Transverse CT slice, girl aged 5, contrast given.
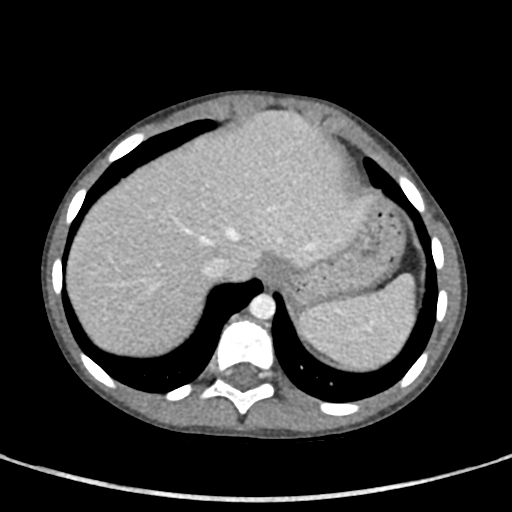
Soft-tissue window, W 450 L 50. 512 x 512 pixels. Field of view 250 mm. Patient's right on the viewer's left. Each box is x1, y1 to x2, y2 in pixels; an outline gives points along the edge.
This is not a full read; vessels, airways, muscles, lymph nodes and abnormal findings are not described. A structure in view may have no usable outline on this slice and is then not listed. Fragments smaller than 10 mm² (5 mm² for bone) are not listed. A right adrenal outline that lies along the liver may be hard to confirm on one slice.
On this slice:
The right lung is at outline [252, 280, 260, 282, 261, 290, 223, 322, 205, 366, 190, 381, 168, 391, 145, 391, 113, 377, 80, 346, 66, 315, 66, 300, 85, 337, 101, 352, 118, 358, 153, 360, 176, 351, 193, 336, 204, 316, 208, 297, 215, 288, 225, 284, 245, 284]; outline [199, 120, 211, 121, 213, 126, 137, 165, 126, 175, 121, 175, 110, 187, 95, 198, 83, 214, 71, 236, 72, 226, 86, 199, 86, 195, 117, 160, 123, 158, 143, 142, 159, 134]. Liver: outline [270, 110, 294, 112, 321, 134, 331, 149, 335, 176, 347, 197, 376, 196, 356, 234, 342, 249, 306, 268, 299, 268, 266, 250, 259, 256, 251, 275, 244, 279, 227, 278, 225, 275, 230, 262, 224, 257, 213, 257, 200, 270, 208, 283, 199, 315, 172, 348, 156, 354, 133, 355, 99, 345, 82, 325, 67, 285, 72, 248, 90, 211, 122, 181, 161, 156, 204, 136, 236, 128, 255, 114]. Spinal canal at outline [242, 363, 250, 365, 256, 373, 255, 382, 248, 388, 238, 387, 234, 384, 231, 378, 232, 369, 236, 365]. Esophagus at outline [266, 258, 271, 259, 288, 268, 291, 271, 291, 276, 289, 279, 284, 280, 274, 275, 265, 275, 262, 272, 261, 264, 263, 260]. Left lung at outline [367, 159, 372, 160, 399, 187, 423, 223, 435, 271, 435, 318, 425, 346, 395, 382, 365, 397, 329, 401, 301, 389, 284, 370, 276, 354, 272, 334, 278, 308, 276, 295, 283, 302, 299, 343, 313, 359, 338, 372, 371, 374, 391, 364, 402, 353, 416, 327, 428, 289, 426, 272, 429, 260, 414, 220, 397, 201, 372, 183, 366, 170]. The stomach is at outline [375, 205, 384, 205, 394, 210, 405, 228, 403, 253, 395, 269, 369, 289, 310, 303, 297, 301, 286, 287, 293, 275, 346, 249, 357, 237]. Spleen at outline [402, 274, 410, 274, 414, 280, 414, 317, 401, 347, 386, 362, 365, 369, 353, 367, 326, 356, 303, 336, 299, 318, 308, 308, 371, 294]. Heart: outline [338, 150, 345, 150, 349, 152, 355, 156, 360, 162, 368, 181, 368, 187, 363, 194, 348, 195, 342, 188, 336, 174, 334, 162, 334, 155]. The skeleton is at x1=52 y1=260 x2=61 y2=293; x1=66 y1=190 x2=85 y2=222; x1=81 y1=355 x2=113 y2=387; x1=109 y1=134 x2=143 y2=161; x1=167 y1=385 x2=190 y2=400; outline [218, 380, 221, 380, 224, 383, 243, 393, 264, 384, 269, 384, 272, 387, 273, 392, 270, 396, 255, 401, 242, 413, 233, 401, 224, 395, 219, 394, 208, 397, 202, 397, 203, 393]; outline [240, 321, 252, 322, 265, 330, 270, 339, 272, 355, 271, 364, 267, 368, 255, 365, 250, 361, 239, 361, 221, 370, 219, 368, 217, 351, 222, 335, 230, 325]; x1=321 y1=403 x2=357 y2=415; x1=400 y1=177 x2=424 y2=211; x1=401 y1=354 x2=426 y2=386; x1=432 y1=238 x2=443 y2=268; x1=437 y1=290 x2=447 y2=320. Outer skin contour at outline [231, 90, 310, 96, 332, 102, 355, 114, 399, 150, 454, 232, 467, 283, 465, 310, 457, 336, 426, 387, 403, 407, 375, 423, 347, 433, 306, 441, 220, 437, 164, 429, 126, 413, 96, 393, 77, 374, 58, 343, 44, 301, 42, 257, 51, 224, 69, 188, 105, 148, 141, 120, 187, 100].